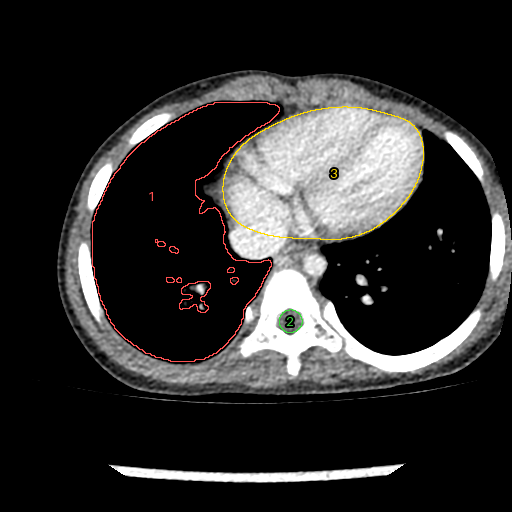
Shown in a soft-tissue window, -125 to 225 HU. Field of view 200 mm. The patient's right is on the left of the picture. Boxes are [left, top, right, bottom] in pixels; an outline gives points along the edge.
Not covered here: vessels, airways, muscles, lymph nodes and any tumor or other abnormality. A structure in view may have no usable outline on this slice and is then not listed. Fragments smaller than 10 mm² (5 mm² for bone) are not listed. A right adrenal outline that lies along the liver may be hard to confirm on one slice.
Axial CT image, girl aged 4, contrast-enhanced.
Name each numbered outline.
1: right lung
2: spinal canal
3: heart
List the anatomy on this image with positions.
Right lung: outline 214,102 267,102 279,107 269,122 230,147 214,169 195,181 195,194 204,200 199,212 213,207 219,211 225,231 223,242 231,256 249,262 268,259 271,266 255,296 243,310 241,324 222,348 204,359 170,361 145,353 125,339 110,322 94,278 92,221 110,179 141,142 185,114 with a hole 198,281 210,284 200,297 208,308 201,312 193,304 181,309 181,301 192,297 183,294 181,289; 45.4 cm²
Liver: [208, 180, 222, 203]
Heart: outline 342,106 398,116 409,121 419,132 423,146 421,170 415,186 401,206 373,229 341,239 279,237 238,223 226,208 222,186 226,168 240,146 258,132 291,116; 32.5 cm²
Spinal canal: [279, 309, 302, 332]
Esophagus: [284, 243, 309, 260]
Left lung: outline 425,133 450,146 479,183 491,229 487,270 475,304 453,330 416,351 383,353 357,339 342,322 334,302 322,292 321,284 330,265 323,248 369,236 408,205 424,182 with a hole 358,271 370,279 370,291 376,300 372,306 363,306 357,300 357,294 363,291 353,282 353,275; 31.9 cm²
Bones: outline 82,244 85,244 87,246 89,252 91,271 99,305 98,320 92,313 86,301 80,281 78,268 78,254 79,248; [88, 164, 111, 209]; [130, 114, 169, 143]; outline 288,269 305,279 318,305 320,317 332,330 338,333 323,315 329,302 343,328 361,345 378,354 401,356 419,352 450,335 474,312 479,311 479,318 460,344 438,360 414,370 387,371 352,357 346,351 346,340 341,335 341,347 337,351 332,352 320,345 311,345 301,351 297,356 299,368 293,375 288,372 289,357 285,353 269,348 246,356 241,352 242,344 258,324 270,279 275,272 with a hole 289,307 299,311 304,321 290,336 275,325 277,315; outline 447,133 457,136 473,152 482,169 482,174 480,178 448,141 446,137; outline 496,214 501,218 504,227 505,244 502,266 498,274 494,278 492,276 490,265 490,254 492,243 492,221
Skin surface: outline 238,71 293,75 340,73 372,79 429,103 460,124 480,143 490,160 510,216 511,282 510,302 499,329 487,348 471,363 455,373 431,381 366,392 187,397 130,387 109,374 88,352 64,309 57,273 62,227 84,169 116,130 156,99 188,84